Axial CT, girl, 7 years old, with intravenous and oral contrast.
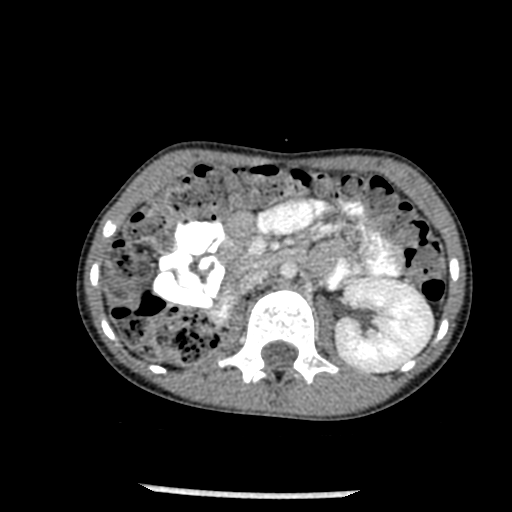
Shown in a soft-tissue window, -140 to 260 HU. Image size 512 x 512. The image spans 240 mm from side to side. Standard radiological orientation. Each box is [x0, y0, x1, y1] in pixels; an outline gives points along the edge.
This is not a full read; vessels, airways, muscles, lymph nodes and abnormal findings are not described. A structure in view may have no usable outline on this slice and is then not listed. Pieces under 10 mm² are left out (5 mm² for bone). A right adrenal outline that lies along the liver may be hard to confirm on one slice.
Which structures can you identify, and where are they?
[{"structure": "vertebral canal", "location": ["[261, 340, 298, 370]"]},
{"structure": "duodenum", "location": ["outline 271,253 303,254 307,256 307,260 303,265 300,265 291,259 285,259 267,267 247,273 240,279 237,285 235,304 228,318 222,323 214,321 211,317 211,310 231,268 247,258"]},
{"structure": "small bowel", "location": ["outline 307,196 319,200 342,196 358,203 376,230 397,248 402,261 399,274 358,274 335,289 322,288 306,268 311,248 333,237 341,238 352,247 359,243 355,224 344,215 332,214 295,233 253,234 224,271 209,307 178,303 154,289 160,259 178,250 175,235 178,222 185,226 194,222 216,222 233,211 259,210"]},
{"structure": "large bowel", "location": ["outline 194,161 208,161 224,168 278,164 306,167 334,176 355,174 368,178 374,173 381,174 399,198 411,200 416,215 429,224 432,235 441,241 446,274 442,302 437,307 433,306 416,285 404,278 402,252 376,227 362,202 341,192 324,197 297,195 259,207 232,209 214,220 185,223 178,219 175,222 172,234 176,248 157,257 156,273 151,281 153,291 168,303 204,311 214,325 219,328 229,326 231,333 220,348 188,367 144,359 125,344 110,318 102,284 104,256 109,242 129,214 177,182 180,175 191,170"]},
{"structure": "left kidney", "location": ["outline 370,277 390,278 408,285 424,299 433,316 432,332 416,354 403,365 379,373 363,371 347,363 339,355 335,341 335,327 341,318 353,318 364,331 374,331 385,317 375,308 355,307 346,302 346,286 352,281"]},
{"structure": "bone", "location": ["[90, 264, 98, 285]", "[101, 320, 114, 339]", "[103, 221, 115, 236]", "[150, 365, 165, 373]", "outline 280,290 295,292 308,303 314,322 314,347 320,357 338,369 335,373 318,372 308,383 293,366 299,353 297,347 282,339 269,341 262,346 260,355 264,366 260,370 265,375 256,381 245,382 242,371 235,365 219,365 220,360 232,357 243,347 251,311 259,299", "[401, 360, 414, 371]", "[436, 320, 448, 340]", "[450, 258, 458, 280]"]},
{"structure": "body surface (skin)", "location": ["outline 185,141 222,142 285,153 371,148 398,154 423,170 455,212 471,260 472,293 467,323 456,347 439,370 417,390 389,407 362,417 331,422 191,407 146,391 116,371 93,342 80,315 76,279 82,246 98,214 126,180 159,151"]}]